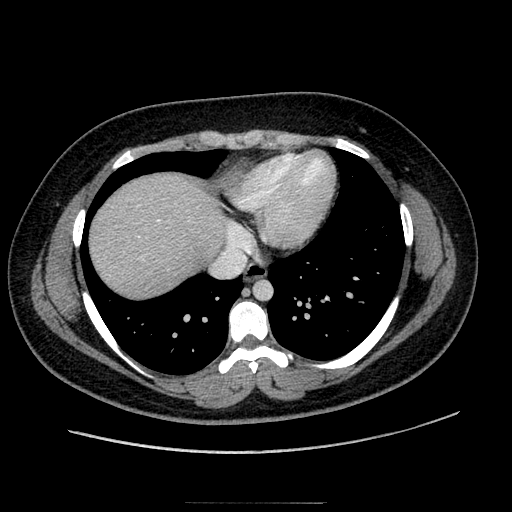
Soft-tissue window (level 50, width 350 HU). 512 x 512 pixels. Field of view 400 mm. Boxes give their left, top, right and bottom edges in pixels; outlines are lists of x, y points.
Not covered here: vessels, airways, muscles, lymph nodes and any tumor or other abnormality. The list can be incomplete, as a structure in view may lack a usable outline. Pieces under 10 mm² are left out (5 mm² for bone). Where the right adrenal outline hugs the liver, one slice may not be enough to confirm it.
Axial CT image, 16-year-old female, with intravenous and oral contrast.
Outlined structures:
| Label | Position |
|---|---|
| Spinal canal | outline (248, 335) (254, 336) (258, 340) (258, 345) (255, 348) (249, 349) (245, 348) (242, 345) (243, 339) |
| Right lung | outline (84, 239) (97, 277) (114, 294) (131, 302) (159, 298) (200, 274) (215, 280) (240, 279) (241, 289) (227, 312) (227, 335) (222, 349) (208, 363) (190, 373) (166, 373) (135, 359) (116, 340) (90, 293) (80, 256) with a hole (185, 313) (192, 316) (186, 324) (181, 320) with a hole (203, 315) (208, 317) (205, 324) (201, 321); outline (210, 150) (222, 150) (225, 152) (225, 155) (208, 175) (196, 175) (175, 169) (142, 173) (116, 187) (103, 200) (91, 218) (87, 219) (88, 211) (96, 195) (104, 183) (119, 168) (149, 154) (161, 152) (207, 152) |
| Left lung | outline (333, 148) (362, 158) (385, 185) (399, 211) (405, 248) (397, 286) (374, 327) (341, 355) (313, 359) (285, 347) (274, 336) (268, 317) (274, 286) (268, 273) (273, 264) (297, 254) (315, 240) (328, 221) (341, 187) (340, 169) (331, 153) with a hole (353, 275) (363, 280) (361, 282) (354, 281) (351, 278) with a hole (345, 290) (354, 294) (352, 300) (345, 296) with a hole (326, 293) (331, 302) (322, 304) (319, 299) with a hole (294, 295) (303, 301) (309, 296) (312, 308) (299, 308) (292, 297) with a hole (304, 311) (310, 314) (308, 320) (303, 318) |
| Heart | outline (294, 148) (316, 148) (327, 152) (337, 168) (338, 188) (325, 221) (312, 238) (295, 251) (281, 252) (268, 249) (255, 239) (220, 193) (217, 181) (223, 169) (239, 158) |
| Esophagus | outline (250, 262) (256, 262) (262, 265) (267, 271) (266, 275) (264, 277) (255, 279) (251, 282) (245, 281) (243, 279) (244, 269) |
| Right breast | outline (160, 104) (166, 105) (169, 108) (169, 114) (161, 124) (146, 133) (99, 149) (82, 151) (79, 148) (78, 143) (80, 139) (99, 124) (131, 110) |
| Left breast | outline (314, 93) (330, 93) (348, 97) (381, 110) (412, 133) (415, 139) (414, 149) (409, 153) (390, 153) (353, 135) (306, 118) (302, 112) (302, 104) (309, 95) |
| Liver | outline (152, 174) (184, 178) (212, 195) (223, 211) (224, 238) (216, 255) (203, 269) (160, 295) (133, 300) (112, 289) (96, 271) (89, 251) (89, 230) (96, 212) (118, 189) (132, 180) |
| Skeleton | outline (82, 210) (84, 212) (83, 228) (81, 232) (81, 239) (79, 243) (76, 245) (73, 240) (73, 225) (75, 219); outline (84, 294) (87, 294) (93, 303) (102, 321) (111, 334) (118, 351) (136, 366) (138, 368) (137, 369) (116, 352) (98, 331) (87, 312) (83, 299); left=114, top=151, right=132, bottom=167; outline (260, 346) (266, 346) (276, 352) (281, 352) (285, 354) (287, 358) (287, 365) (281, 367) (268, 357) (263, 356) (256, 358) (254, 360) (257, 364) (257, 368) (254, 372) (248, 365) (251, 361) (243, 359) (235, 361) (224, 373) (220, 371) (220, 363) (226, 360) (238, 348) (254, 350); outline (242, 302) (251, 302) (257, 305) (265, 314) (267, 332) (262, 339) (249, 332) (239, 341) (235, 341) (232, 337) (230, 314) (231, 311); outline (396, 299) (397, 305) (385, 331) (364, 355) (352, 364) (344, 367) (320, 367) (321, 365) (338, 360) (357, 347) (373, 331) (394, 300); outline (339, 139) (360, 148) (368, 156) (363, 157) (347, 149) (337, 146) (336, 144); outline (402, 205) (407, 209) (412, 223) (413, 234) (410, 243) (406, 242) (404, 236) (404, 228) (402, 224) (400, 209) |
| Outer skin contour | outline (272, 92) (324, 92) (370, 104) (408, 128) (453, 177) (465, 198) (475, 229) (477, 278) (469, 310) (446, 350) (410, 381) (350, 407) (310, 417) (243, 425) (192, 425) (139, 415) (95, 399) (52, 374) (36, 358) (18, 328) (10, 304) (7, 269) (18, 223) (55, 161) (93, 127) (136, 108) (180, 100) |